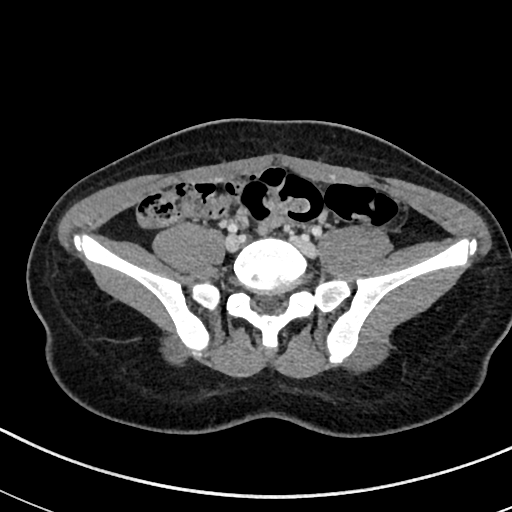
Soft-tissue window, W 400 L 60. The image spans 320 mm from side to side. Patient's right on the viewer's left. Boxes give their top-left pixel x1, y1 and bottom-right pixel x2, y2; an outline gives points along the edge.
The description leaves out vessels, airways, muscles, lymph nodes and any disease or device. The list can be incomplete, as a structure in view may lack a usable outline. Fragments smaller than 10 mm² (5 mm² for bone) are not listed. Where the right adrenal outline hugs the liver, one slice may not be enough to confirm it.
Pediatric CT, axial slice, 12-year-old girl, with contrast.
Anatomy:
Small intestine: outline [182, 197, 189, 198, 198, 219, 187, 218, 183, 214, 178, 205, 178, 199]; outline [271, 165, 283, 166, 286, 168, 285, 175, 278, 185, 271, 186, 255, 178, 247, 179, 241, 185, 238, 195, 239, 202, 231, 206, 219, 194, 218, 188, 223, 182, 244, 174, 260, 172]; outline [240, 206, 244, 208, 247, 212, 247, 217, 249, 220, 248, 225, 241, 229, 236, 225, 233, 218]; outline [272, 215, 283, 216, 287, 218, 289, 222, 280, 225, 267, 235, 259, 235, 257, 232, 257, 225]; x1=319 y1=209 x2=328 y2=223
Large intestine: outline [198, 180, 213, 180, 216, 182, 218, 195, 230, 207, 225, 215, 213, 219, 202, 218, 192, 200, 188, 196, 181, 196, 175, 200, 182, 214, 179, 221, 155, 229, 145, 229, 139, 225, 134, 211, 141, 197, 172, 184]; outline [288, 172, 312, 181, 323, 197, 332, 183, 373, 187, 391, 196, 398, 205, 398, 211, 391, 220, 379, 226, 346, 221, 325, 203, 319, 215, 304, 224, 281, 214, 272, 214, 262, 220, 254, 219, 240, 201, 243, 184, 249, 180, 258, 180, 276, 187]
Skeleton: outline [84, 235, 123, 260, 178, 283, 187, 309, 201, 322, 208, 334, 207, 344, 199, 350, 187, 346, 179, 336, 165, 306, 152, 291, 119, 270, 89, 260, 84, 251, 79, 250, 74, 242, 75, 236, 81, 238]; outline [200, 284, 209, 284, 213, 286, 218, 292, 219, 297, 217, 303, 212, 309, 203, 305, 194, 298, 193, 288, 194, 286]; outline [338, 280, 346, 283, 349, 294, 329, 311, 323, 311, 315, 304, 308, 315, 292, 318, 278, 330, 277, 344, 274, 347, 264, 345, 262, 331, 245, 318, 232, 315, 226, 306, 228, 298, 232, 294, 244, 293, 249, 297, 250, 309, 259, 316, 279, 316, 286, 311, 291, 295, 305, 291, 313, 296, 319, 285]; outline [268, 238, 291, 244, 304, 258, 305, 269, 289, 283, 280, 283, 271, 289, 258, 289, 247, 286, 236, 275, 234, 263, 246, 246]; outline [463, 239, 476, 242, 475, 250, 471, 254, 468, 253, 464, 264, 428, 271, 388, 291, 366, 316, 352, 351, 340, 362, 330, 360, 328, 335, 338, 319, 350, 309, 358, 289, 356, 282, 358, 279, 385, 275, 411, 267]
Outer skin contour: outline [226, 118, 319, 120, 363, 130, 450, 177, 488, 208, 510, 240, 511, 328, 496, 348, 482, 384, 464, 404, 436, 421, 384, 436, 337, 437, 275, 418, 257, 419, 210, 433, 183, 435, 140, 429, 106, 419, 78, 404, 59, 386, 46, 361, 44, 331, 26, 285, 30, 250, 46, 216, 69, 188, 103, 166, 168, 134]